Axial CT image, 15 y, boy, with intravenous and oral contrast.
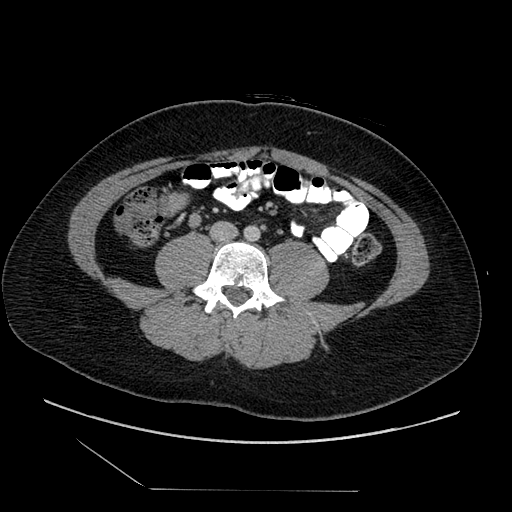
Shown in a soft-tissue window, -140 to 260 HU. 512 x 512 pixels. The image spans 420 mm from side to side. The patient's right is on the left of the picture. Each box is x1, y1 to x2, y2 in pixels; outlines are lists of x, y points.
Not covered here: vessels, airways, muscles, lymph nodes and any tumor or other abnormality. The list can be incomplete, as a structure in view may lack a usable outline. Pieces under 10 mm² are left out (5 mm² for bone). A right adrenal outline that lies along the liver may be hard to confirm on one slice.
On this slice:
Large intestine at outline [143, 185, 157, 186, 168, 197, 169, 203, 158, 238, 149, 247, 138, 250, 116, 232, 112, 226, 111, 219, 123, 196, 133, 188]; outline [364, 233, 373, 235, 379, 241, 382, 248, 380, 252, 369, 261, 361, 265, 355, 265, 352, 262, 350, 255, 356, 240]. Small intestine: outline [258, 158, 272, 160, 305, 175, 321, 175, 332, 187, 349, 192, 365, 204, 369, 216, 366, 226, 334, 262, 328, 261, 318, 251, 312, 239, 334, 223, 343, 208, 339, 201, 289, 203, 269, 189, 241, 211, 234, 211, 212, 198, 213, 184, 200, 189, 177, 215, 167, 219, 172, 203, 168, 193, 183, 188, 180, 183, 183, 168, 207, 162]; outline [292, 214, 299, 223, 303, 224, 306, 227, 303, 235, 300, 238, 294, 237, 290, 231, 289, 218]. Bones: outline [237, 242, 248, 244, 263, 254, 266, 260, 269, 287, 282, 299, 269, 306, 262, 303, 259, 310, 255, 307, 246, 308, 235, 317, 233, 311, 218, 300, 211, 311, 207, 312, 205, 308, 208, 301, 197, 295, 194, 290, 208, 278, 218, 251, 227, 244] with a hole [226, 284, 236, 287, 243, 284, 253, 290, 253, 295, 243, 304, 235, 307, 220, 290]. The skin surface is at outline [253, 98, 297, 102, 370, 129, 409, 158, 445, 202, 463, 236, 475, 269, 481, 323, 470, 354, 437, 383, 398, 403, 348, 419, 323, 423, 268, 419, 215, 405, 164, 403, 136, 397, 75, 373, 32, 350, 14, 333, 2, 295, 1, 269, 26, 220, 75, 162, 119, 128, 162, 108, 201, 100].